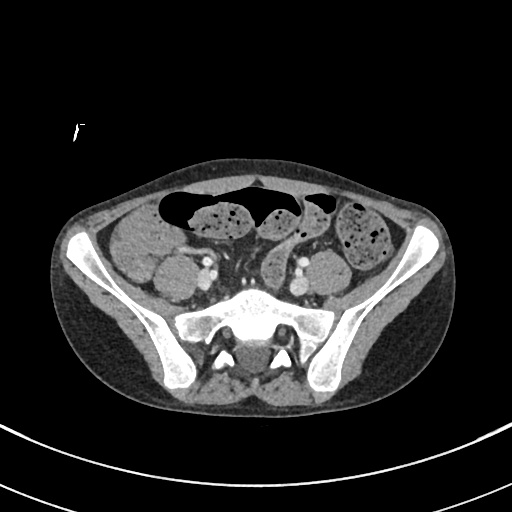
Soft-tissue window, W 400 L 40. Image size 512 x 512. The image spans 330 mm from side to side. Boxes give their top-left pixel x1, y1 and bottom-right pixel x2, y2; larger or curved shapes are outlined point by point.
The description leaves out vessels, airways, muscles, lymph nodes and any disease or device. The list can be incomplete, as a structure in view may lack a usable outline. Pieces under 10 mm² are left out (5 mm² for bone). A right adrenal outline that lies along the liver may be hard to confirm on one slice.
Pediatric CT, axial slice, 5-year-old boy, contrast given.
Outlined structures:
The small intestine is at outline [147, 204, 154, 204, 156, 216, 164, 224, 182, 232, 186, 240, 177, 244, 169, 254, 159, 256, 151, 277, 146, 281, 138, 282, 117, 267, 110, 254, 110, 246, 118, 239, 117, 225, 120, 220, 135, 208]. The large intestine is at outline [244, 186, 288, 192, 298, 199, 300, 205, 303, 195, 318, 192, 334, 195, 339, 208, 348, 201, 359, 202, 383, 219, 393, 252, 369, 269, 352, 266, 344, 255, 336, 232, 336, 216, 333, 215, 324, 232, 291, 247, 286, 257, 283, 281, 273, 289, 262, 276, 261, 264, 283, 239, 264, 238, 255, 229, 236, 238, 211, 237, 175, 227, 158, 216, 158, 203, 168, 192, 184, 190, 213, 194]; outline [180, 245, 210, 248, 214, 251, 217, 259, 214, 260, 209, 255, 203, 253, 198, 254, 180, 252, 176, 249]. Skeleton: outline [82, 232, 87, 235, 102, 265, 115, 284, 138, 305, 163, 318, 194, 366, 195, 376, 187, 387, 170, 388, 164, 383, 163, 366, 146, 327, 121, 300, 86, 275, 66, 255, 71, 238]; outline [251, 289, 265, 292, 281, 302, 333, 313, 327, 335, 314, 343, 315, 348, 304, 361, 301, 358, 302, 341, 295, 328, 286, 323, 278, 323, 267, 339, 258, 339, 253, 345, 244, 343, 228, 325, 220, 326, 208, 343, 180, 337, 175, 325, 177, 316, 203, 310]; x1=215 y1=351 x2=233 y2=368; x1=271 y1=349 x2=290 y2=368; outline [418, 226, 427, 228, 436, 237, 438, 247, 435, 253, 429, 261, 391, 289, 363, 317, 343, 359, 337, 386, 331, 391, 316, 391, 308, 380, 308, 370, 312, 360, 333, 333, 343, 313, 371, 297, 390, 278]. Outer skin contour: outline [223, 158, 278, 159, 314, 166, 415, 203, 441, 223, 451, 243, 455, 264, 453, 310, 439, 349, 414, 379, 383, 399, 351, 409, 296, 417, 225, 417, 144, 405, 108, 387, 82, 363, 62, 331, 50, 287, 52, 248, 63, 225, 78, 212, 165, 174].